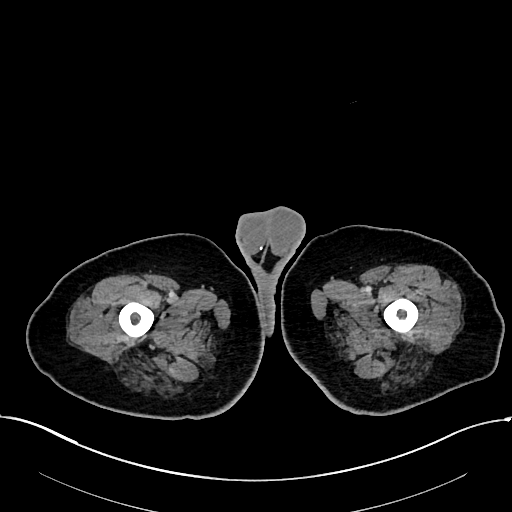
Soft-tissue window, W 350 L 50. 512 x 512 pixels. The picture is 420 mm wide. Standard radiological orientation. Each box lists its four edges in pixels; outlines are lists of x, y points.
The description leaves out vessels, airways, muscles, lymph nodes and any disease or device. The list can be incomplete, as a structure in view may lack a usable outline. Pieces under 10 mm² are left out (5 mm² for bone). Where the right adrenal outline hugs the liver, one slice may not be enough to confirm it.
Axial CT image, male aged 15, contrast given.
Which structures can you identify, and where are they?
- Gonads: left=239, top=212, right=267, bottom=254; left=270, top=207, right=304, bottom=256
- Bone: left=119, top=302, right=153, bottom=336; left=384, top=298, right=417, bottom=332
- Body surface (skin): outline (272, 208) (288, 208) (296, 212) (302, 218) (309, 238) (360, 224) (416, 232) (454, 248) (483, 277) (503, 319) (503, 340) (493, 371) (478, 381) (403, 411) (388, 415) (361, 415) (333, 403) (294, 360) (282, 337) (274, 333) (263, 348) (249, 386) (228, 409) (201, 419) (153, 419) (89, 403) (59, 387) (34, 364) (26, 344) (30, 317) (56, 283) (79, 264) (113, 248) (166, 234) (202, 236) (239, 263) (242, 256) (236, 242) (236, 229) (240, 219)